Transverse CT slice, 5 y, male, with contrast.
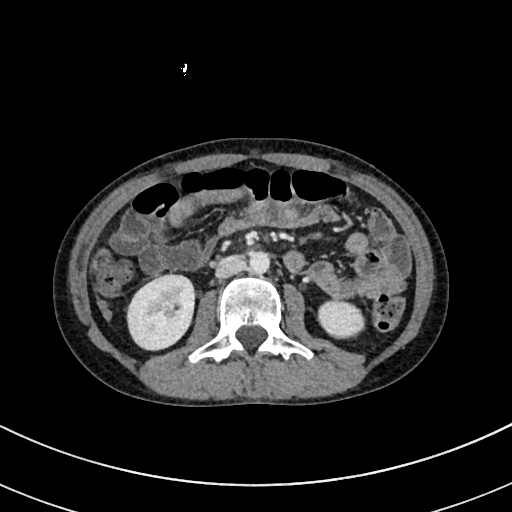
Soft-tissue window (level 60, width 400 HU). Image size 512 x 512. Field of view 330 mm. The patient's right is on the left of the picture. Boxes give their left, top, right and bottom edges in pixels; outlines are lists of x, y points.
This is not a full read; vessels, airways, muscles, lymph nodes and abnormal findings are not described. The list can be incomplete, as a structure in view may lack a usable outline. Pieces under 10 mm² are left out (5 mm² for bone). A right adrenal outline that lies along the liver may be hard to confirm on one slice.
Structures:
[{"structure": "small intestine", "location": ["outline (221, 166) (327, 172) (343, 179) (354, 192) (355, 199) (352, 202) (335, 198) (325, 202) (340, 217) (335, 221) (321, 219) (289, 228) (257, 225) (230, 233) (216, 242) (208, 260) (194, 270) (164, 270) (148, 274) (140, 268) (136, 255) (124, 256) (111, 247) (110, 236) (132, 199) (144, 188) (158, 182) (174, 183) (188, 172)", "outline (290, 250) (299, 252) (303, 255) (305, 259) (304, 266) (296, 274) (288, 270) (282, 258) (283, 255)", "outline (373, 207) (378, 208) (391, 221) (394, 229) (408, 241) (412, 265) (405, 279) (407, 287) (398, 293) (380, 291) (372, 297) (332, 297) (308, 276) (307, 269) (314, 262) (325, 261) (332, 264) (338, 278) (355, 277) (355, 257) (345, 248) (345, 243) (353, 232) (368, 234) (367, 221)"]},
{"structure": "large intestine", "location": ["outline (100, 247) (108, 248) (115, 260) (126, 258) (131, 260) (135, 266) (134, 276) (123, 284) (122, 291) (115, 297) (103, 296) (96, 286) (96, 274) (91, 267) (91, 263) (95, 251)", "left=98, top=300, right=112, bottom=320", "outline (379, 294) (401, 296) (404, 298) (405, 301) (404, 308) (398, 324) (394, 328) (386, 331) (376, 329) (372, 322) (372, 304) (374, 299)"]},
{"structure": "right kidney", "location": ["outline (169, 274) (183, 276) (193, 286) (194, 303) (191, 319) (183, 334) (172, 344) (159, 349) (147, 349) (140, 346) (130, 333) (127, 322) (128, 307) (140, 288) (155, 278)"]},
{"structure": "left kidney", "location": ["outline (330, 300) (344, 301) (354, 305) (363, 316) (364, 326) (362, 330) (357, 334) (347, 338) (335, 337) (328, 333) (320, 324) (318, 319) (318, 309) (323, 303)"]},
{"structure": "bones", "location": ["outline (244, 278) (268, 282) (274, 287) (280, 301) (279, 328) (285, 336) (312, 353) (309, 359) (297, 352) (291, 353) (286, 359) (280, 352) (274, 354) (260, 351) (259, 347) (267, 339) (268, 332) (258, 323) (250, 321) (235, 331) (235, 337) (242, 346) (241, 350) (233, 349) (218, 361) (211, 356) (195, 362) (189, 360) (192, 353) (218, 334) (220, 300) (225, 288) (232, 281)"]},
{"structure": "skin surface", "location": ["outline (225, 138) (292, 138) (343, 150) (377, 168) (421, 207) (443, 248) (449, 296) (437, 339) (409, 372) (380, 389) (326, 403) (189, 407) (147, 401) (117, 391) (94, 376) (74, 355) (58, 326) (52, 295) (56, 257) (73, 220) (102, 189) (132, 168) (167, 152)"]}]